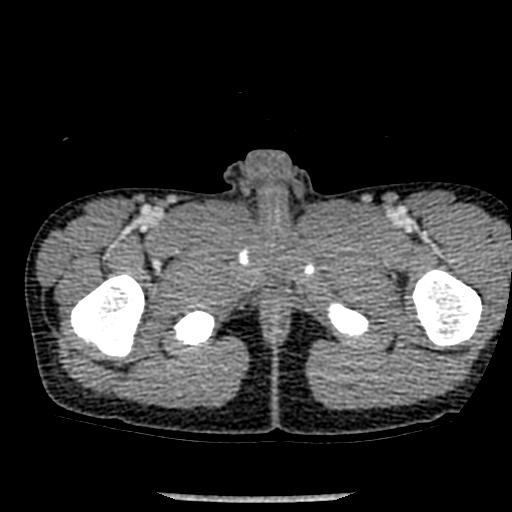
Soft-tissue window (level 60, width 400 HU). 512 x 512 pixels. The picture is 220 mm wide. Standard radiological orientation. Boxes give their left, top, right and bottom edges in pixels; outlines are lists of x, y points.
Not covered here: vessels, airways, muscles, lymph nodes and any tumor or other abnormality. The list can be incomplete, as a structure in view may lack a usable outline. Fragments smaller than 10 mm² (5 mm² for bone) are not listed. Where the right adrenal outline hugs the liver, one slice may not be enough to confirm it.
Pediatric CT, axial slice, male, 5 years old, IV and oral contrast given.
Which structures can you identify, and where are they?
Right proximal femur: outline (118, 275) (125, 275) (134, 280) (143, 295) (143, 309) (130, 348) (125, 355) (120, 356) (102, 351) (94, 342) (78, 333) (71, 320) (72, 311) (85, 297)
Rectum: left=266, top=299, right=286, bottom=335
Left proximal femur: outline (432, 270) (444, 272) (467, 286) (476, 293) (480, 301) (480, 314) (472, 333) (454, 344) (442, 345) (430, 339) (413, 299) (418, 281)
Other bones: left=174, top=311, right=214, bottom=345; left=328, top=303, right=367, bottom=337
Skin surface: outline (264, 149) (289, 157) (323, 190) (339, 192) (414, 181) (451, 182) (483, 190) (510, 211) (511, 274) (507, 300) (510, 305) (489, 359) (464, 402) (447, 415) (426, 423) (343, 436) (180, 433) (89, 417) (59, 405) (46, 391) (40, 378) (24, 293) (28, 253) (45, 220) (76, 198) (115, 188) (211, 190) (221, 183) (237, 161)